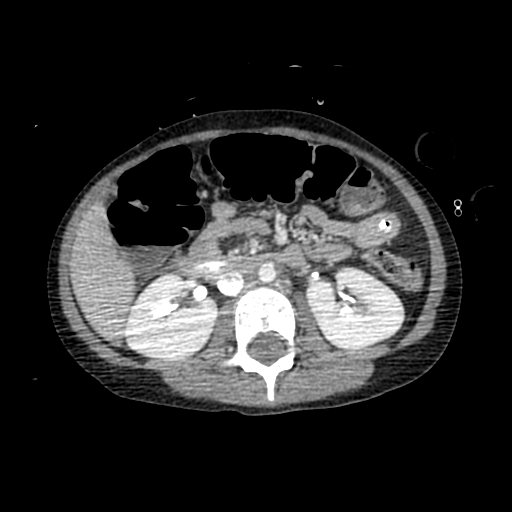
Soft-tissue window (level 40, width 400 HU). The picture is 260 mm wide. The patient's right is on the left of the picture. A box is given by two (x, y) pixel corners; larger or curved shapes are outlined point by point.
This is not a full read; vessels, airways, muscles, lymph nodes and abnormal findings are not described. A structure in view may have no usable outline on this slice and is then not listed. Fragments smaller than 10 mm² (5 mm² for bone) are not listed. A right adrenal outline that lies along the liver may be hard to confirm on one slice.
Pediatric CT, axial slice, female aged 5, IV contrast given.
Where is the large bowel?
Outline (237, 130) (280, 132) (340, 146) (372, 167) (386, 192) (387, 202) (371, 213) (348, 217) (317, 202) (278, 205) (215, 198) (208, 204) (209, 218) (200, 232) (174, 250) (166, 262) (142, 283) (141, 276) (119, 249) (106, 222) (104, 201) (111, 181) (123, 168) (163, 146); outline (368, 250) (381, 250) (409, 259) (421, 270) (424, 277) (423, 284) (418, 288) (405, 288) (398, 285) (366, 260) (363, 254).
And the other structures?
Liver: outline (98, 198) (107, 234) (133, 279) (117, 345) (104, 338) (84, 315) (70, 276) (69, 262) (76, 236) (88, 209)
Duodenum: (196, 261)-(227, 272); outline (292, 245) (297, 245) (301, 248) (308, 262) (305, 265) (289, 266) (275, 259) (264, 259) (252, 269) (245, 269) (238, 265) (237, 262) (240, 258) (252, 255) (273, 254)
Small bowel: outline (216, 201) (238, 204) (239, 207) (232, 217) (234, 219) (243, 217) (265, 219) (269, 223) (270, 228) (266, 232) (258, 234) (234, 234) (221, 237) (218, 241) (218, 248) (224, 255) (235, 256) (232, 260) (222, 257) (185, 259) (183, 257) (184, 252) (214, 218) (212, 203); outline (309, 204) (320, 209) (328, 219) (342, 223) (359, 222) (378, 212) (390, 209) (397, 216) (399, 232) (379, 243) (362, 248) (354, 247) (350, 255) (341, 259) (312, 265) (305, 247) (331, 244) (335, 237) (299, 212) (299, 208)
Right kidney: outline (163, 276) (180, 276) (192, 283) (187, 295) (175, 306) (177, 310) (207, 298) (211, 298) (216, 305) (215, 322) (209, 337) (197, 351) (188, 355) (144, 355) (134, 350) (126, 340) (126, 325) (135, 301) (147, 286)
Left kidney: outline (347, 266) (362, 270) (390, 288) (404, 309) (403, 321) (393, 334) (375, 343) (354, 348) (339, 347) (324, 336) (306, 291) (316, 280) (334, 282) (338, 273)
Bone: outline (259, 288) (271, 288) (280, 293) (286, 298) (294, 314) (295, 327) (291, 343) (279, 332) (269, 329) (258, 331) (245, 345) (245, 352) (252, 359) (266, 366) (288, 354) (293, 355) (292, 365) (280, 371) (275, 377) (272, 400) (267, 396) (267, 384) (261, 374) (256, 371) (247, 372) (239, 364) (228, 365) (226, 363) (239, 350) (234, 325) (237, 302) (247, 292)
Body surface (skin): outline (269, 108) (310, 112) (348, 128) (402, 164) (439, 205) (453, 233) (461, 264) (461, 301) (447, 346) (416, 379) (376, 397) (338, 407) (246, 415) (224, 410) (169, 407) (113, 393) (74, 360) (60, 340) (52, 320) (46, 274) (50, 248) (62, 217) (95, 174) (159, 130) (200, 114)